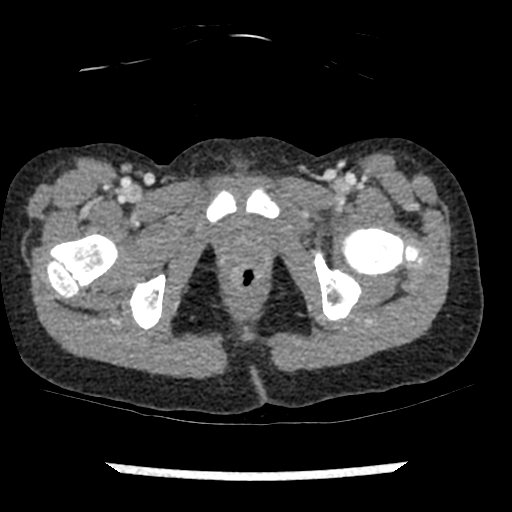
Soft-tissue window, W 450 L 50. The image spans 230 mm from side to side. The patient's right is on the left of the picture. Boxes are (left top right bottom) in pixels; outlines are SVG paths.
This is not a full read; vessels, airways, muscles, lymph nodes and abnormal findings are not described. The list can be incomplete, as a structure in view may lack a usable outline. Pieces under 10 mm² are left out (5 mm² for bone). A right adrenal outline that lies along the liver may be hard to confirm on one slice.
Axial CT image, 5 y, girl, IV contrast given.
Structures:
[{"structure": "right proximal femur", "location": ["outline M95 233L114 242L118 251L117 260L95 280L82 286L73 297L66 298L53 288L49 280L47 269L52 256L50 251L59 243Z"]},
{"structure": "rectum", "location": ["outline M240 258H250L258 260L261 264L263 272L260 287L254 293L246 296L236 294L231 290L228 284L227 276L230 264L233 261Z"]},
{"structure": "left proximal femur", "location": ["outline M362 227L377 228L393 234L406 245L419 250L422 255L421 262L418 264L402 260L393 269L381 274H367L356 270L349 264L344 255L343 243L348 233Z"]},
{"structure": "other bones", "location": ["outline M161 274L165 278L161 315L155 324L146 329L140 326L134 319L129 301L137 284L148 282Z", "outline M222 191L228 192L233 197L236 209L235 211L227 213L212 222L208 219L206 212L214 199Z", "outline M256 189H261L277 206L279 212L275 217L270 218L259 213L248 212L246 210L247 200Z", "outline M317 253L321 255L326 266L330 270L333 271L337 269L348 275L360 288L361 292L357 301L345 317L331 320L323 312L320 283L313 262Z"]},
{"structure": "skin surface", "location": ["outline M212 136L268 137L311 152H325L370 138H400L421 146L438 158L463 192L477 242L483 307L477 336L464 358L446 373L423 383L339 397L299 408H272L236 416L147 409L70 391L37 374L23 358L1 302V209L20 169L45 151L97 143L116 144L157 160H166Z"]}]